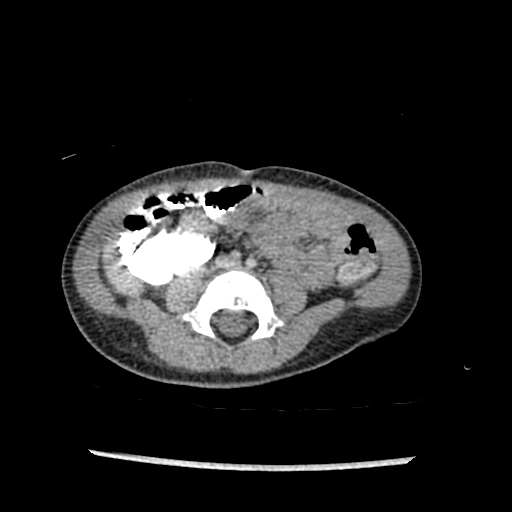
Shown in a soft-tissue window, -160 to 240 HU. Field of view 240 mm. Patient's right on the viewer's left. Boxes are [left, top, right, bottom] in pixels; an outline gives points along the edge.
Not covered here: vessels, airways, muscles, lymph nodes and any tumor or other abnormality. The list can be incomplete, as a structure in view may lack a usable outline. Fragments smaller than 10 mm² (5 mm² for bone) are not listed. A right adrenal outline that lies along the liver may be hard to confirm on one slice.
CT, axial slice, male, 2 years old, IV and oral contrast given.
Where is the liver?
Outline 109,237 114,243 117,257 120,262 131,273 145,283 144,292 137,298 130,298 119,293 111,285 105,275 102,264 102,253 104,244.
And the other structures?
- Skeleton: outline 233,270 253,276 262,286 273,312 283,322 281,326 274,329 271,335 253,339 252,337 259,327 259,320 253,311 245,308 236,310 223,307 214,311 209,318 212,337 196,331 192,327 192,323 183,318 184,314 190,313 197,306 206,288 215,278
- Outer skin contour: outline 196,162 222,162 243,168 283,166 302,169 337,180 382,205 407,230 419,255 421,286 408,318 383,338 325,365 252,387 212,389 169,384 132,373 106,358 83,336 64,296 61,272 70,238 86,213 116,189 147,174